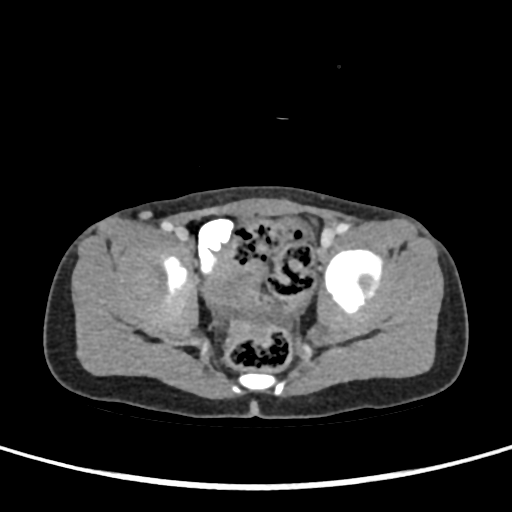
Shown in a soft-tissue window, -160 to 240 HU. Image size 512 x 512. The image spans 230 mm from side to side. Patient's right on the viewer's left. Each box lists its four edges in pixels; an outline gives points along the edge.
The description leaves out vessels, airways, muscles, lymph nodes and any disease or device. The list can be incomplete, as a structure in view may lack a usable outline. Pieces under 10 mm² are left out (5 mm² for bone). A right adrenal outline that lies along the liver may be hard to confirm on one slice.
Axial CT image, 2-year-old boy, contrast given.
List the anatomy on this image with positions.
Small bowel: left=197, top=218, right=233, bottom=275
Large bowel: outline (287, 216) (298, 216) (311, 226) (316, 254) (316, 282) (311, 297) (292, 313) (287, 313) (280, 301) (270, 308) (256, 305) (252, 301) (250, 287) (258, 269) (237, 269) (227, 258) (236, 224)
Bladder: outline (223, 250) (226, 250) (225, 260) (232, 269) (236, 271) (256, 270) (249, 283) (248, 295) (250, 301) (247, 303) (218, 305) (210, 303) (204, 295) (204, 283) (207, 277) (215, 269) (218, 257)
Rectum: outline (237, 319) (285, 329) (289, 334) (292, 345) (292, 357) (287, 366) (272, 372) (250, 372) (231, 367) (225, 360) (225, 352) (231, 342) (228, 332) (230, 324)
Bone: left=164, top=257, right=186, bottom=293; left=240, top=374, right=274, bottom=389; left=325, top=250, right=381, bottom=313
Body surface (skin): outline (238, 186) (284, 186) (320, 192) (394, 210) (409, 216) (429, 231) (450, 255) (465, 299) (468, 343) (462, 367) (455, 379) (432, 396) (402, 405) (286, 420) (184, 417) (90, 399) (61, 384) (46, 360) (43, 326) (52, 280) (75, 239) (99, 220) (126, 208)